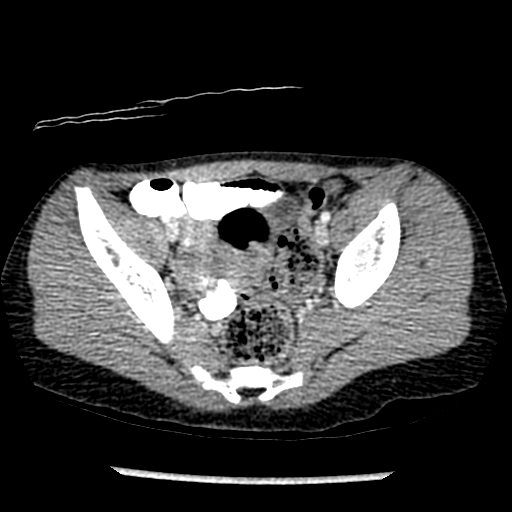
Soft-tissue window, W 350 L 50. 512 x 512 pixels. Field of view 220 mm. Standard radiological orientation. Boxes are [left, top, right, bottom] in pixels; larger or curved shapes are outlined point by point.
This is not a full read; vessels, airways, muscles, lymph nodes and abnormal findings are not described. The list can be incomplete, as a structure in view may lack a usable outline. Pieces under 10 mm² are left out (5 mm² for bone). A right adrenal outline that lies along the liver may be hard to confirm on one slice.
CT, axial slice, girl aged 4, with intravenous and oral contrast.
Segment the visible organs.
[{"structure": "small intestine", "location": ["outline 164,176 178,183 261,176 284,189 260,206 241,205 230,209 209,226 211,238 231,254 243,256 261,252 268,262 266,291 239,303 219,320 205,318 177,286 170,270 171,251 167,238 138,214 130,201 130,192 137,183"]},
{"structure": "large intestine", "location": ["[210, 206, 274, 252]", "outline 331,177 341,182 341,190 333,204 316,218 313,226 316,239 326,248 322,291 310,308 304,308 274,289 271,281 272,255 281,238 296,231 304,191 311,185"]},
{"structure": "rectum", "location": ["outline 264,299 280,300 290,308 295,320 294,338 290,348 280,360 266,366 247,367 228,362 221,343 224,325 243,305"]},
{"structure": "urinary bladder", "location": ["[267, 195, 297, 224]"]},
{"structure": "skeleton", "location": ["outline 77,187 89,188 116,235 157,272 164,284 173,316 173,333 166,341 156,336 141,320 138,321 137,315 90,253 80,225 75,190", "outline 195,366 205,370 212,379 223,382 227,382 232,378 231,370 240,367 267,368 273,374 281,378 289,377 297,372 301,372 302,379 300,385 283,389 268,400 261,400 259,398 267,389 264,386 252,387 240,385 235,389 235,392 239,396 239,400 233,402 216,389 206,389 203,386 204,382 198,380 191,370", "outline 388,203 395,205 399,221 399,243 394,264 383,283 368,298 359,305 346,306 338,299 334,289 338,260 350,242"]},
{"structure": "outer skin contour", "location": ["outline 246,150 402,158 436,172 461,193 483,227 506,297 506,308 493,349 472,385 444,397 397,402 363,421 334,429 288,433 201,429 141,419 67,399 35,381 20,354 1,303 4,299 1,261 25,219 51,184 69,169 87,163 155,162 196,154"]}]